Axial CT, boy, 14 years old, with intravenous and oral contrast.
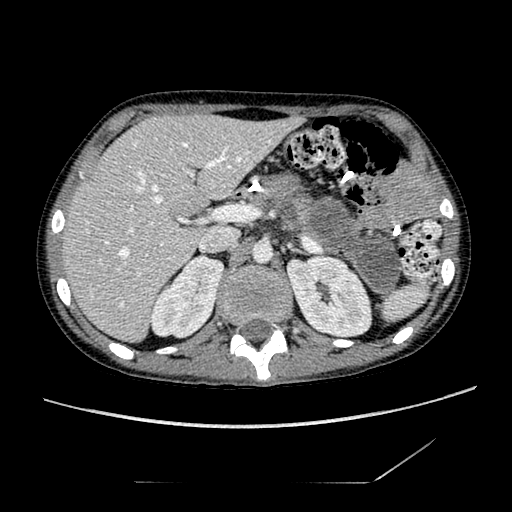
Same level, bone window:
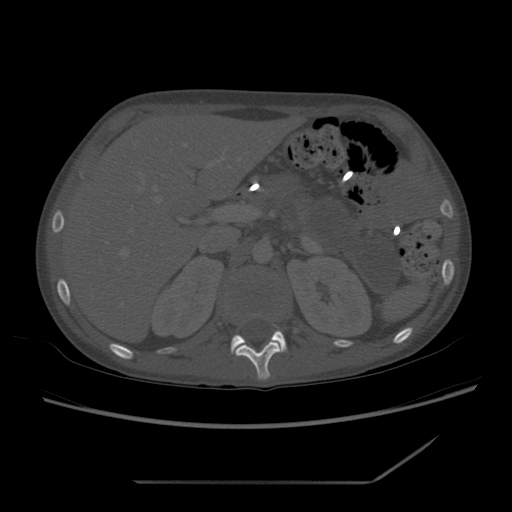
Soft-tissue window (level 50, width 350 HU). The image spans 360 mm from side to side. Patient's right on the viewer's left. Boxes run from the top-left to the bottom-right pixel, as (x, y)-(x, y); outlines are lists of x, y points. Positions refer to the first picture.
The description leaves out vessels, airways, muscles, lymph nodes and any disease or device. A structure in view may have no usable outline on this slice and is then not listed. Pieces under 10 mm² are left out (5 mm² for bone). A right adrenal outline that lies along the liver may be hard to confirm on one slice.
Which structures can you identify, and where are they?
| Label | Position |
|---|---|
| Spinal canal | (242, 317)-(270, 340) |
| Liver | outline (163, 115) (216, 115) (245, 121) (303, 116) (306, 121) (256, 163) (229, 195) (210, 201) (199, 212) (178, 221) (182, 228) (202, 227) (199, 241) (191, 256) (168, 277) (155, 295) (145, 336) (137, 342) (126, 342) (96, 327) (77, 303) (63, 261) (64, 231) (74, 194) (88, 179) (105, 149) (136, 124) |
| Spleen | (382, 284)-(427, 322) |
| Stomach | (247, 173)-(302, 199) |
| Pancreas | outline (299, 189) (335, 198) (349, 212) (357, 232) (385, 238) (394, 246) (400, 272) (390, 291) (374, 291) (350, 261) (326, 251) (269, 203) |
| Duodenum | (230, 183)-(252, 201) |
| Small intestine | outline (350, 118) (371, 122) (385, 132) (432, 191) (437, 203) (437, 216) (416, 218) (395, 236) (374, 235) (357, 229) (355, 210) (339, 194) (336, 183) (336, 174) (347, 160) (341, 126) |
| Large intestine | outline (325, 116) (335, 116) (339, 119) (340, 124) (337, 129) (343, 142) (346, 154) (345, 161) (333, 171) (325, 169) (320, 164) (304, 171) (291, 168) (285, 160) (284, 141) (290, 134) (310, 127) (314, 120); (397, 217)-(442, 286) |
| Right kidney | outline (199, 255) (220, 260) (224, 265) (209, 317) (197, 330) (186, 337) (156, 335) (152, 329) (151, 318) (157, 297) (172, 283) (184, 266) |
| Left kidney | outline (315, 256) (330, 256) (342, 261) (360, 280) (369, 299) (371, 312) (371, 324) (363, 333) (347, 337) (328, 335) (316, 330) (304, 317) (288, 275) (287, 263) (290, 260) |
| Bones | (52, 210)-(64, 232); (57, 279)-(70, 304); (109, 343)-(133, 359); (157, 347)-(175, 353); outline (276, 330) (279, 330) (282, 333) (285, 340) (286, 349) (282, 352) (276, 352) (272, 355) (268, 362) (268, 371) (270, 374) (265, 379) (260, 379) (258, 377) (255, 366) (245, 356) (237, 356) (230, 351) (231, 341) (232, 338) (236, 334) (238, 334) (245, 340) (245, 343) (248, 346) (258, 352) (270, 340) (272, 334); (333, 339)-(352, 347); (393, 327)-(412, 343); (440, 199)-(453, 217); (441, 259)-(454, 284) |
| Skin surface | outline (174, 90) (351, 94) (382, 100) (406, 113) (424, 132) (447, 166) (461, 194) (469, 223) (471, 258) (467, 281) (453, 313) (436, 335) (412, 355) (356, 375) (305, 385) (256, 389) (143, 381) (104, 367) (81, 352) (54, 320) (40, 289) (36, 242) (44, 205) (69, 157) (107, 112) (136, 96) |